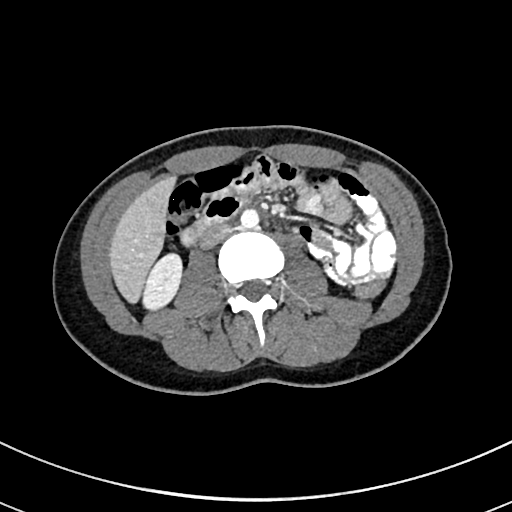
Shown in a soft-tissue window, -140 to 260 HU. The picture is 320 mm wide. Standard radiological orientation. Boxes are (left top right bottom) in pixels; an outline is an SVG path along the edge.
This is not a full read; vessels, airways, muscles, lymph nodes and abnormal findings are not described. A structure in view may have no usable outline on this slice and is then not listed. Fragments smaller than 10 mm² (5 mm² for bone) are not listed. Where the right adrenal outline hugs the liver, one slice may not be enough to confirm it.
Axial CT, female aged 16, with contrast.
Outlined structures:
- Spinal canal: outline M249 280H259L265 286V292L257 301L249 300L240 292L242 286Z
- Liver: outline M171 176H175V181L167 201L163 244L145 276L139 299L130 303L120 292L112 275L110 249L114 232L126 209L140 194Z; 18.1 cm²
- Duodenum: outline M226 195L243 196L250 199L251 202L247 203L231 220L217 222L209 226L195 244L189 247L184 246L180 240L183 230L195 222L202 215L204 208L213 199Z; 5.8 cm²
- Small intestine: outline M258 154H265L274 162H289L308 172L328 173L333 177L347 172L367 187L375 196L395 239L396 259L390 277L339 285L323 268L329 257L314 258L300 235L301 225H313L339 241L362 244L365 238L355 230L361 208L352 198L349 199L353 214L343 225L297 210L294 205L298 195L292 185L282 189L260 187L253 197L228 193L209 198L228 186Z; 37.6 cm²
- Large intestine: outline M231 163L239 164L241 166V173L235 176L226 186L210 194L203 202L200 211L190 216L188 223L180 230L177 237L168 240L165 236L168 204L170 195L178 183L198 172Z; outline M376 279L384 280L386 283L385 288L377 297L370 300H361L357 299L354 296L355 286Z; 11.9 cm²
- Right kidney: outline M169 253H175L181 258L182 273L179 287L173 298L165 306L156 310H148L142 303L147 276L156 262L161 257Z; 6.5 cm²
- Bones: outline M242 231H255L266 235L278 246L284 261L283 267L276 274L263 279L250 277L235 283H230L222 275L218 265L219 252L229 238Z; outline M266 294H269L277 305L273 309L269 308L264 310L262 313V327L264 331V339L262 344L260 342L258 331L252 315L247 310L243 309L234 312L228 299L230 297L234 298L238 295H242L251 302H257Z
- Skin surface: outline M277 124L323 130L366 144L400 164L429 193L443 220L452 262L447 296L433 325L391 365L361 379L327 387L260 383L212 395H183L136 385L103 367L66 331L53 298L52 271L56 249L78 206L118 167L154 146L212 128Z